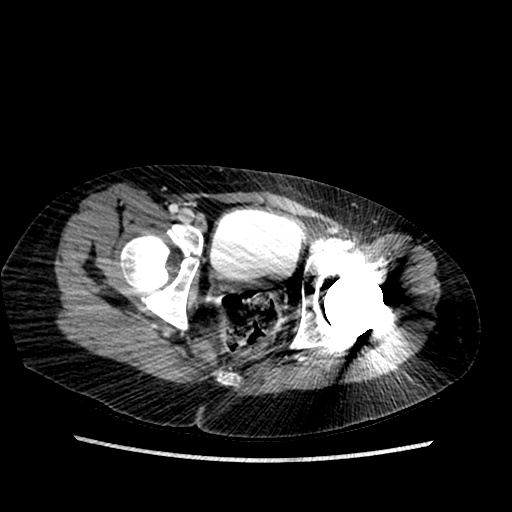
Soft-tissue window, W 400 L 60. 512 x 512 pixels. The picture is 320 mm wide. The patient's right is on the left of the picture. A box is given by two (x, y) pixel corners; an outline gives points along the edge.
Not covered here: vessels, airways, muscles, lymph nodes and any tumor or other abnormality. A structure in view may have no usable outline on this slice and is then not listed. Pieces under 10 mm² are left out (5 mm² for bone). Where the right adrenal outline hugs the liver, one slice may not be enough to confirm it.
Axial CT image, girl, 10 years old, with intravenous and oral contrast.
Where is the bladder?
Outline (246, 205) (280, 210) (304, 224) (306, 240) (301, 261) (290, 279) (276, 283) (241, 283) (223, 279) (211, 271) (208, 245) (216, 220) (226, 210); area 25.6 cm².
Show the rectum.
Outline (246, 286) (261, 287) (270, 291) (279, 304) (281, 321) (274, 338) (261, 353) (246, 360) (237, 360) (227, 353) (222, 343) (218, 301) (222, 294); area 14.7 cm².
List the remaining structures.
Head of the right femur: outline (143, 236) (158, 238) (169, 251) (164, 262) (164, 267) (167, 271) (167, 279) (162, 285) (151, 290) (142, 290) (131, 285) (124, 276) (121, 265) (121, 253) (124, 247) (130, 241); area 8.3 cm²
Remaining bones: (134, 288)-(138, 292); outline (174, 225) (197, 228) (201, 232) (203, 240) (199, 254) (191, 251) (189, 253) (192, 258) (198, 261) (198, 265) (189, 285) (185, 306) (187, 324) (185, 329) (167, 322) (148, 309) (142, 300) (142, 297) (145, 298) (147, 296) (145, 293) (147, 291) (157, 288) (162, 290) (168, 286) (177, 277) (181, 264) (186, 257) (182, 249) (167, 233); (218, 373)-(237, 384); outline (326, 253) (364, 266) (374, 266) (369, 272) (379, 276) (377, 283) (383, 294) (383, 303) (391, 311) (389, 321) (384, 329) (370, 328) (343, 347) (334, 348) (326, 344) (291, 347) (301, 320) (302, 291) (306, 300) (312, 300) (319, 277) (314, 265) (306, 269) (307, 260) (312, 254)
Body surface (skin): outline (154, 164) (203, 164) (300, 176) (347, 190) (399, 214) (431, 238) (460, 268) (471, 286) (481, 327) (473, 363) (446, 389) (389, 417) (335, 431) (274, 439) (223, 437) (195, 429) (144, 423) (38, 375) (25, 363) (12, 333) (1, 297) (1, 265) (33, 220) (64, 192) (110, 172)